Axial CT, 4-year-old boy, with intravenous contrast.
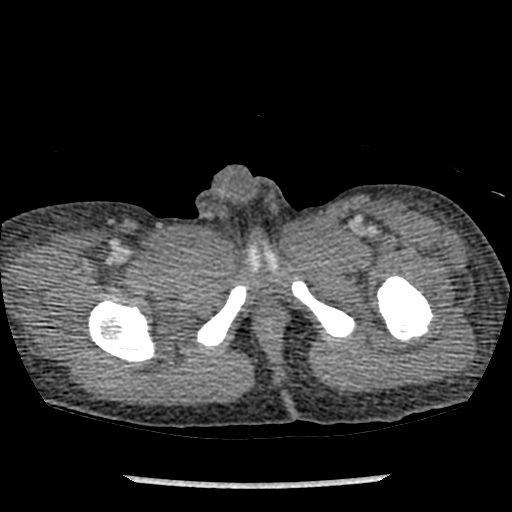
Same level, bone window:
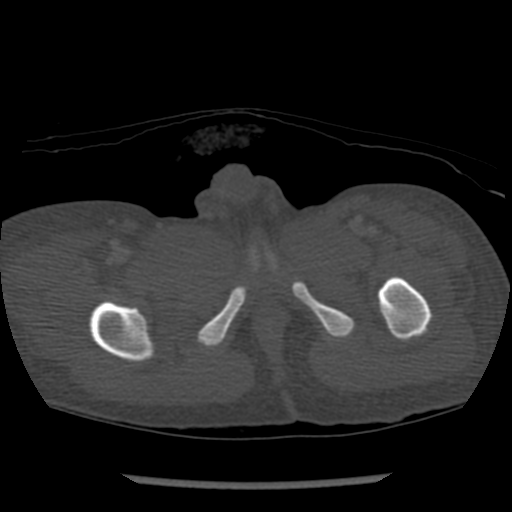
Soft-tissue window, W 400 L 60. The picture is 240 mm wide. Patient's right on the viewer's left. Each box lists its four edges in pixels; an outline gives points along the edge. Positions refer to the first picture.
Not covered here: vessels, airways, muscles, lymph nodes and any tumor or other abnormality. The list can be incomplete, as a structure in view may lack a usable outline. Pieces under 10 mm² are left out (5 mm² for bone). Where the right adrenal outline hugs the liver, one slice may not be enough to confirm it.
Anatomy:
[{"structure": "gonad", "location": ["left=200, top=198, right=232, bottom=220"], "area": "area 1.1 cm²"},
{"structure": "upper right femur", "location": ["outline (106, 299) (139, 306) (143, 310) (154, 344) (154, 356) (151, 359) (139, 362) (124, 361) (106, 353) (91, 340) (86, 328) (87, 316) (97, 302)"], "area": "area 7.3 cm²"},
{"structure": "upper left femur", "location": ["outline (388, 275) (400, 276) (409, 280) (429, 299) (433, 306) (434, 316) (430, 327) (416, 339) (397, 340) (386, 329) (377, 306) (376, 294) (381, 280)"], "area": "area 6.3 cm²"},
{"structure": "remaining bones", "location": ["outline (237, 286) (245, 287) (245, 299) (231, 321) (224, 338) (216, 345) (204, 345) (197, 340) (198, 332) (222, 309) (231, 291)", "outline (295, 281) (301, 281) (304, 283) (310, 294) (319, 302) (335, 308) (349, 316) (354, 322) (352, 330) (344, 337) (337, 337) (328, 333) (313, 311) (294, 295) (292, 291) (292, 284)"]},
{"structure": "body surface (skin)", "location": ["outline (229, 166) (240, 166) (266, 178) (288, 199) (301, 206) (319, 204) (348, 189) (371, 184) (419, 186) (433, 190) (458, 205) (481, 230) (510, 278) (510, 302) (495, 344) (467, 397) (451, 407) (384, 423) (328, 426) (293, 423) (205, 429) (106, 422) (76, 415) (51, 404) (38, 389) (22, 359) (1, 303) (1, 223) (28, 210) (77, 201) (122, 202) (163, 216) (182, 216) (193, 208) (211, 180)"]}]